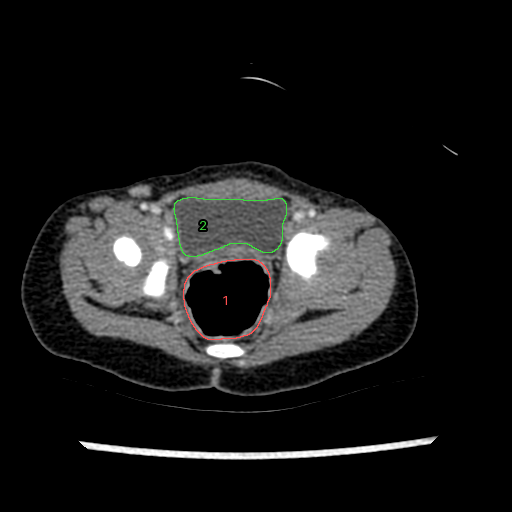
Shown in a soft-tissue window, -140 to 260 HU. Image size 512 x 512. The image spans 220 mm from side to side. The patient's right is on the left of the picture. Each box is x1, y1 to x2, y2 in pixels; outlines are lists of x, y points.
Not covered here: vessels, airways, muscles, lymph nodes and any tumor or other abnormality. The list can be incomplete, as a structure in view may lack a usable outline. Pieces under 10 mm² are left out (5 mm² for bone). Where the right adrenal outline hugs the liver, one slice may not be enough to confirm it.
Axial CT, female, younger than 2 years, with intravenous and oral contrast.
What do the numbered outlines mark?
1: rectum
2: urinary bladder
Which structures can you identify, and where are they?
The right femoral head is at x1=115 y1=238 x2=138 y2=264. The urinary bladder is at outline [187, 197, 244, 200, 282, 198, 286, 203, 286, 215, 280, 245, 272, 252, 262, 252, 246, 243, 230, 243, 202, 255, 185, 255, 179, 244, 173, 208, 177, 200]. The rectum is at outline [234, 259, 255, 259, 265, 266, 270, 277, 270, 297, 257, 327, 251, 333, 236, 338, 207, 339, 195, 329, 188, 317, 183, 299, 184, 283, 194, 270]. The other bones are at x1=144 y1=261 x2=168 y2=295; x1=206 y1=344 x2=243 y2=357; x1=287 y1=232 x2=326 y2=277. The outer skin contour is at outline [242, 160, 276, 166, 346, 196, 374, 214, 395, 235, 411, 265, 417, 292, 415, 325, 401, 347, 384, 359, 309, 387, 275, 395, 240, 397, 218, 391, 149, 389, 61, 357, 38, 340, 24, 311, 22, 276, 40, 229, 61, 204, 81, 194, 160, 174].